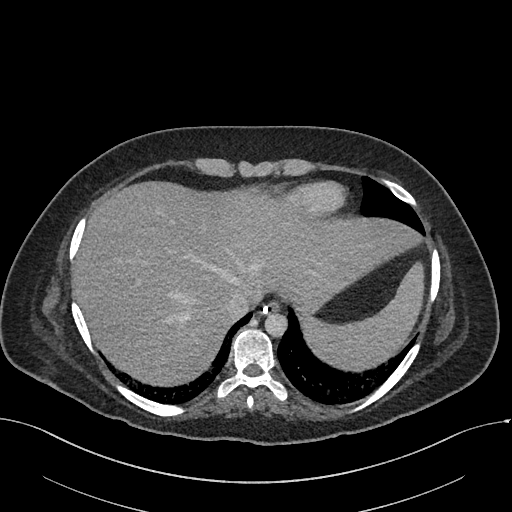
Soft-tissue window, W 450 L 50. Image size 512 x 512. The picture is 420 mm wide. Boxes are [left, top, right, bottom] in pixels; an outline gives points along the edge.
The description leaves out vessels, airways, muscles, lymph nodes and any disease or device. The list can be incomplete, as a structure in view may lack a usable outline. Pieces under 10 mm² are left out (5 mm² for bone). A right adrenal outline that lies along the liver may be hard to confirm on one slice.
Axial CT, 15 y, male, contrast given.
Structures:
- Liver: outline 151,181 168,182 203,193 260,189 277,196 288,210 303,219 382,217 416,231 423,237 423,242 370,271 309,315 298,313 292,302 276,290 263,293 254,305 249,305 241,293 232,293 223,305 231,325 223,333 209,363 186,382 169,386 149,385 116,366 93,340 82,310 73,297 72,265 92,213 122,189
- Right lung: [157, 390, 172, 398]; outline 204,374 212,374 213,378 196,395 178,403 174,403 171,400 171,398 172,400 174,399 174,396 176,394 175,389 180,387 189,388 193,382; outline 223,344 229,347 229,352 221,367 217,369 218,367 214,364 214,361; [239, 316, 248, 324]
- Vertebral canal: [244, 364, 261, 376]
- Esophagus: [257, 302, 279, 318]
- Left lung: outline 291,312 297,319 301,337 313,356 334,370 345,374 354,374 365,380 369,387 366,394 351,401 343,395 339,396 336,402 324,403 304,394 293,384 284,372 278,358 278,346 288,330 288,316; outline 364,177 374,180 386,188 399,200 409,205 419,219 423,228 422,231 420,232 406,223 390,217 380,215 365,215 361,210 362,200 364,197 364,189 362,184 362,179; [378, 368, 389, 379]; [389, 353, 403, 368]
- Heart: [284, 180, 349, 218]
- Spleen: outline 420,258 424,269 421,307 413,327 393,354 371,368 348,371 330,365 312,352 302,332 299,317 314,317 332,325 370,318 396,295 402,280
- Bone: outline 81,220 84,220 84,230 82,237 76,252 70,258 70,244 72,237 77,225; outline 74,303 79,308 83,316 90,338 91,349 84,341 74,320 72,313 72,304; outline 118,386 125,388 153,402 163,405 175,406 181,409 182,411 175,415 159,415 153,413 129,400 118,389; outline 247,330 261,332 268,338 272,348 273,365 267,372 275,382 278,382 283,387 286,394 283,400 277,397 262,383 255,387 240,383 224,396 218,396 218,389 222,383 233,378 237,373 234,361 234,342 243,331 with a hole 249,363 254,365 259,364 265,372 260,376 248,377 242,373 242,370; [247, 396, 253, 406]; outline 416,345 418,346 417,353 401,377 380,397 367,405 359,409 356,409 370,398 384,384 405,358 409,351; outline 385,181 400,186 413,198 415,202 411,203 399,198 394,194 390,186; [431, 250, 439, 299]
- Body surface (skin): outline 186,126 340,128 378,138 414,158 449,195 487,267 497,301 499,335 485,370 472,383 434,405 375,429 309,443 258,445 241,441 196,441 143,431 105,417 15,367 0,347 1,289 38,217 81,168 107,150 137,136